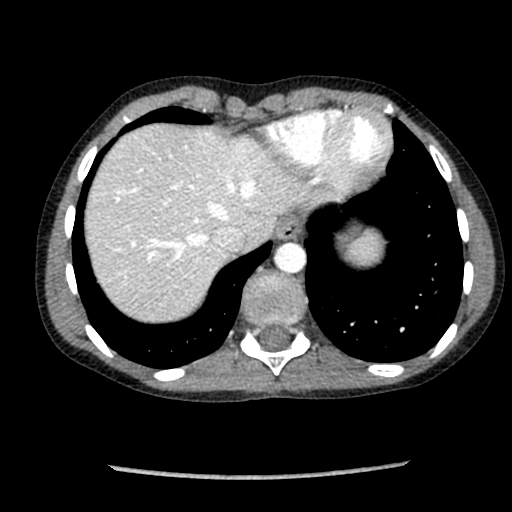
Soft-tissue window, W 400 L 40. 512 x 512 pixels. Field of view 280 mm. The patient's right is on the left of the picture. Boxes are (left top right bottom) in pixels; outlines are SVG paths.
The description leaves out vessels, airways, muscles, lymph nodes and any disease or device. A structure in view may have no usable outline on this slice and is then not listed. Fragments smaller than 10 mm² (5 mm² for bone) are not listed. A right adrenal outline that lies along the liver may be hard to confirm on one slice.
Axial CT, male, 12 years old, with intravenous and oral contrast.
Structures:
| Structure | Location |
|---|---|
| Right lung | outline M98 159L83 202V244L95 283L107 301L133 322L161 326L188 320L203 308L216 277L226 266L270 244L267 256L241 287L237 312L225 337L205 355L174 367L146 365L112 348L90 321L74 271L72 234L85 182Z; outline M169 107L182 108L184 110L195 112L204 117L205 121L200 123H184L178 121H150L147 123L131 127L137 120L146 114L161 108Z; about 29.8 cm² on this slice |
| Liver | outline M153 124L211 126L247 133L279 166L309 184L337 192L342 197L304 211L280 215L266 240L219 267L202 301L191 313L161 322L136 319L109 299L96 277L86 242L85 216L92 184L109 151L126 134Z; about 91.5 cm² on this slice |
| Heart | outline M352 106L371 108L382 114L393 135V148L384 169L374 180L355 191L330 189L294 173L260 141L263 127L280 118L311 110Z; about 25.5 cm² on this slice |
| Spinal canal | (260 325 290 350) |
| Esophagus | (276 216 300 240); about 1.4 cm² on this slice |
| Left lung | outline M395 121L420 142L447 188L461 244V290L451 321L430 347L406 359L373 361L341 349L314 317L306 289L308 249L305 243L312 235L310 221L315 215L327 212L331 219L328 231L330 255L343 272L360 277L386 264L393 239L381 224L354 205L388 176L395 149Z; about 64.8 cm² on this slice |
| Spleen | (344 228 384 265); about 3.3 cm² on this slice |
| Skeleton | (64 206 74 236); (65 264 76 293); (77 147 96 180); (85 325 111 356); (155 369 183 381); outline M300 332L308 340L309 346L303 353L290 358L281 367L277 374H275L270 366L265 362L256 357L248 355L241 347L242 341L249 333L257 342L262 351L280 352L289 349Z; (369 365 402 377); outline M430 146H433L447 163L451 174V178L448 181L445 179L438 169L430 151Z; (431 324 456 357); (458 210 468 241); (463 262 473 293) |
| Outer skin contour | outline M188 75L250 83L302 75L347 76L386 86L423 113L453 143L478 177L499 228L505 262L504 285L493 318L477 342L452 366L420 385L344 399L276 398L223 403L167 399L121 385L66 356L48 335L36 299V239L48 192L72 147L118 97L145 82Z |